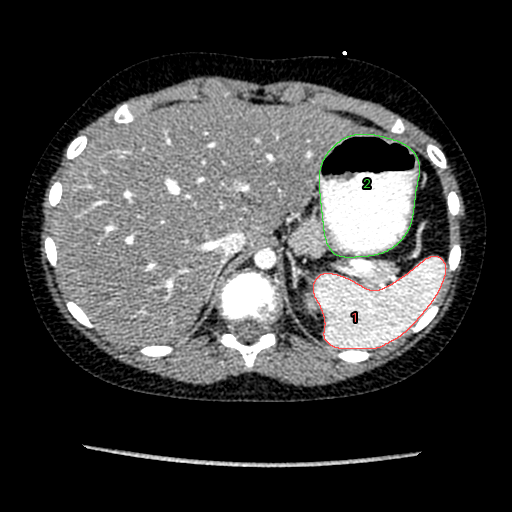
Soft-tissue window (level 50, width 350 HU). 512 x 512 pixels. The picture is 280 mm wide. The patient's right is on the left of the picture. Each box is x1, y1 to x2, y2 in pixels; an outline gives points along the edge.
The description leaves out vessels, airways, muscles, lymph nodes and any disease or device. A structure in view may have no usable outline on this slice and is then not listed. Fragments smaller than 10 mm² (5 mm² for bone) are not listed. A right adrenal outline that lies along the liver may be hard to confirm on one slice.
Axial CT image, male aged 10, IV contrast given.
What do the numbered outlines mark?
1: spleen
2: stomach
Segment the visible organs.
| Structure | Location |
|---|---|
| Liver | outline [210, 101, 311, 109, 333, 114, 362, 128, 338, 137, 323, 152, 313, 192, 298, 211, 283, 216, 274, 230, 238, 247, 220, 262, 199, 313, 181, 336, 155, 345, 135, 345, 116, 340, 91, 321, 60, 282, 52, 219, 62, 198, 64, 176, 86, 148, 106, 132, 164, 107] |
| Vertebral canal | x1=233 y1=322 x2=261 y2=341 |
| Left adrenal | outline [286, 249, 289, 249, 298, 266, 312, 278, 310, 284, 308, 284, 304, 277, 299, 275, 297, 277, 296, 288, 292, 289, 292, 268, 288, 257, 285, 253] |
| Pancreas | x1=287 y1=216 x2=325 y2=258; x1=357 y1=261 x2=397 y2=286 |
| Left kidney | x1=306 y1=293 x2=316 y2=312 |
| Spleen | outline [430, 256, 438, 256, 445, 263, 443, 281, 431, 303, 400, 336, 376, 348, 338, 348, 324, 339, 324, 317, 313, 293, 313, 283, 320, 274, 337, 274, 367, 289, 378, 290] |
| Stomach | outline [354, 134, 374, 134, 405, 144, 417, 157, 419, 176, 411, 223, 402, 239, 382, 253, 344, 257, 334, 254, 326, 243, 319, 170, 327, 152, 341, 139] |
| Bone | x1=45 y1=238 x2=57 y2=265; x1=49 y1=182 x2=62 y2=205; x1=67 y1=136 x2=86 y2=158; x1=67 y1=302 x2=91 y2=326; x1=115 y1=105 x2=132 y2=123; x1=142 y1=345 x2=170 y2=356; x1=221 y1=272 x2=275 y2=319; outline [265, 323, 267, 323, 271, 328, 269, 332, 274, 337, 274, 343, 269, 347, 260, 350, 256, 354, 253, 364, 249, 367, 246, 365, 246, 362, 242, 354, 237, 349, 225, 346, 221, 341, 222, 337, 225, 334, 231, 334, 240, 344, 244, 346, 252, 346, 256, 344, 260, 340, 260, 338, 267, 333, 262, 327]; x1=339 y1=349 x2=368 y2=362; x1=392 y1=120 x2=403 y2=132; x1=412 y1=306 x2=437 y2=331; x1=427 y1=145 x2=445 y2=168; x1=447 y1=192 x2=459 y2=214; x1=448 y1=245 x2=460 y2=269 |
| Body surface (skin) | outline [179, 52, 215, 52, 252, 58, 350, 57, 400, 76, 433, 106, 473, 171, 483, 201, 486, 234, 481, 272, 469, 307, 452, 338, 427, 365, 398, 383, 350, 397, 291, 402, 192, 401, 147, 395, 102, 381, 74, 363, 54, 342, 34, 304, 22, 257, 22, 210, 34, 168, 59, 128, 106, 80, 142, 60] |